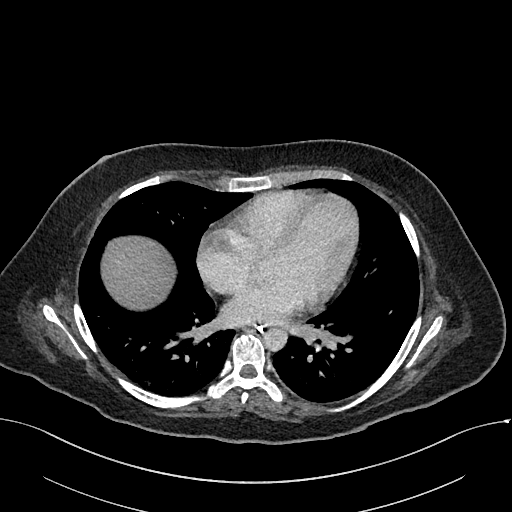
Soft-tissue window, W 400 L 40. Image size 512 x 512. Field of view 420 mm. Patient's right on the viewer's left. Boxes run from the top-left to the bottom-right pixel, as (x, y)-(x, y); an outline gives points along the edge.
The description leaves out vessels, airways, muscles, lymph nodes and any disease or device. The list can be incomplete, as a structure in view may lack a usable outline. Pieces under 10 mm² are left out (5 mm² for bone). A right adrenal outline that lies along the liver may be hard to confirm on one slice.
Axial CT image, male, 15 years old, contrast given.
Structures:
Right lung: outline (167, 182) (184, 182) (213, 192) (249, 194) (244, 201) (212, 221) (199, 238) (195, 267) (202, 287) (213, 301) (213, 316) (204, 323) (195, 317) (188, 329) (176, 331) (173, 334) (175, 338) (170, 337) (162, 349) (169, 350) (188, 339) (197, 346) (220, 331) (231, 330) (233, 336) (217, 374) (194, 391) (180, 394) (162, 392) (149, 379) (135, 381) (115, 365) (94, 338) (78, 293) (82, 262) (109, 210) (143, 188) with a hole (123, 233) (155, 237) (172, 252) (178, 264) (180, 273) (169, 298) (149, 312) (129, 312) (119, 307) (107, 295) (99, 278) (98, 262) (103, 246) (111, 237) with a hole (144, 344) (148, 347) (140, 352) (139, 348) with a hole (173, 353) (178, 353) (180, 358) (171, 360) with a hole (184, 353) (190, 356) (187, 363) (183, 360)
Liver: outline (128, 235) (144, 236) (160, 244) (172, 257) (176, 269) (167, 296) (158, 304) (138, 311) (130, 310) (116, 301) (107, 291) (101, 275) (101, 263) (107, 244) (115, 238)
Heart: outline (310, 188) (323, 188) (345, 198) (357, 212) (361, 249) (349, 280) (326, 309) (293, 329) (261, 320) (236, 328) (223, 324) (217, 317) (216, 303) (207, 292) (196, 264) (204, 233) (214, 222) (259, 193)
Spinal canal: outline (247, 364) (253, 366) (255, 370) (255, 376) (244, 377) (241, 375) (240, 372) (242, 367)
Esophagus: outline (254, 322) (268, 324) (269, 329) (263, 334) (262, 337) (258, 337) (252, 332) (250, 327)
Left lung: outline (319, 179) (356, 182) (389, 205) (415, 255) (419, 281) (415, 316) (388, 365) (362, 389) (331, 401) (313, 401) (298, 394) (286, 384) (274, 366) (274, 355) (286, 347) (290, 338) (300, 338) (313, 349) (305, 357) (308, 363) (324, 348) (332, 359) (340, 345) (348, 354) (353, 351) (347, 345) (354, 338) (352, 334) (337, 335) (327, 328) (332, 325) (330, 322) (316, 325) (310, 321) (324, 312) (350, 282) (358, 264) (363, 233) (358, 210) (347, 197) (326, 187) (299, 185)
Bones: outline (44, 306) (49, 306) (53, 310) (60, 323) (72, 337) (85, 357) (83, 357) (77, 350) (64, 330) (55, 322) (50, 321) (45, 316) (43, 312); outline (75, 305) (78, 306) (83, 315) (85, 323) (94, 342) (95, 351) (86, 343) (78, 329) (74, 316); outline (157, 176) (159, 178) (157, 183) (155, 182) (145, 185) (126, 195) (121, 197) (120, 196) (128, 188) (155, 178); outline (120, 380) (123, 380) (146, 392) (165, 398) (198, 399) (195, 399) (185, 405) (177, 407) (159, 407) (145, 402) (130, 393) (120, 383); outline (250, 334) (257, 338) (263, 347) (264, 361) (262, 373) (264, 377) (274, 384) (280, 392) (282, 397) (280, 401) (274, 400) (258, 385) (247, 389) (235, 385) (219, 397) (215, 398) (209, 394) (210, 388) (216, 386) (234, 369) (234, 342) (243, 335) (247, 336) with a hole (245, 363) (252, 363) (254, 365) (258, 373) (256, 377) (243, 378) (239, 375) (239, 370); (222, 362)-(230, 375); outline (265, 176) (267, 176) (270, 180) (270, 185) (268, 187) (264, 187) (258, 190) (255, 189) (243, 191) (228, 189) (229, 183) (233, 178) (263, 178); (242, 392)-(247, 402); outline (418, 318) (420, 319) (420, 326) (414, 342) (403, 361) (391, 376) (373, 393) (361, 401) (349, 407) (346, 407) (341, 411) (334, 411) (338, 408) (343, 408) (349, 405) (361, 397) (381, 377) (398, 353) (410, 329); (343, 175)-(350, 179); outline (400, 215) (403, 215) (409, 221) (413, 228) (418, 245) (417, 254) (404, 229); outline (437, 318) (441, 319) (439, 329) (425, 343) (409, 366) (408, 363) (416, 353) (424, 336)
Skin surface: outline (324, 138) (368, 144) (406, 160) (420, 170) (447, 201) (491, 277) (505, 317) (505, 341) (501, 354) (489, 372) (476, 383) (432, 405) (394, 415) (354, 433) (330, 439) (269, 445) (190, 439) (145, 431) (113, 421) (32, 377) (0, 366) (1, 269) (20, 249) (56, 197) (95, 162) (110, 154) (164, 142) (250, 147)